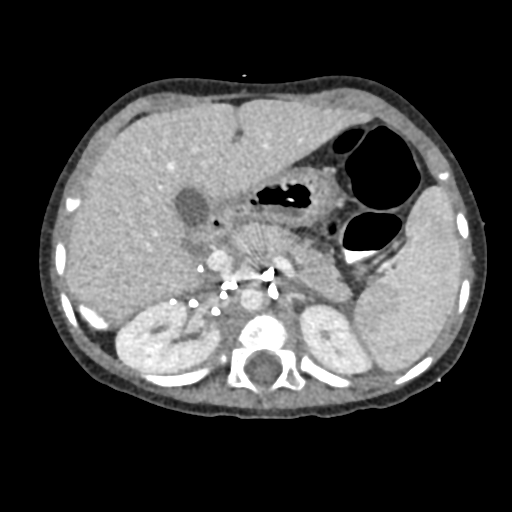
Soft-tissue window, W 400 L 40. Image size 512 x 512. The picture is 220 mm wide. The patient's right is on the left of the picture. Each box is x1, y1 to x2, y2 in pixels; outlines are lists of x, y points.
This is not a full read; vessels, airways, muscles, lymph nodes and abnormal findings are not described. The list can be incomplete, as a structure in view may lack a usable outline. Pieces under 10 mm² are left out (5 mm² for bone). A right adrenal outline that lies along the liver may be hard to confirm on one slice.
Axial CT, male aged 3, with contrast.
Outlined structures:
| Label | Position |
|---|---|
| Liver | outline [257, 100, 351, 109, 368, 112, 371, 117, 344, 127, 229, 200, 218, 201, 195, 185, 180, 185, 173, 193, 172, 206, 177, 218, 187, 228, 184, 244, 195, 256, 202, 279, 191, 292, 161, 297, 118, 324, 109, 322, 89, 305, 75, 305, 65, 278, 70, 231, 86, 182, 107, 144, 120, 131, 152, 114, 208, 104, 228, 104, 239, 108] |
| Large intestine | outline [79, 305, 84, 305, 92, 309, 107, 322, 110, 326, 110, 329, 103, 332, 97, 332, 89, 328, 75, 310, 75, 307]; outline [375, 122, 395, 128, 408, 139, 421, 165, 423, 183, 401, 209, 404, 227, 400, 236, 377, 254, 347, 266, 338, 248, 338, 235, 346, 218, 358, 205, 344, 178, 342, 158, 328, 146, 343, 130] |
| Right kidney | outline [162, 302, 181, 303, 187, 309, 179, 340, 200, 338, 214, 329, 220, 333, 216, 348, 203, 362, 171, 375, 147, 373, 126, 365, 118, 357, 115, 345, 118, 332, 129, 321, 146, 308] |
| Gallbladder | x1=173 y1=186 x2=210 y2=227 |
| Duodenum | outline [253, 186, 261, 192, 265, 201, 267, 208, 266, 220, 251, 220, 238, 223, 223, 237, 209, 243, 192, 243, 186, 240, 189, 229, 201, 228, 208, 222, 214, 204, 229, 202] |
| Pancreas | outline [244, 223, 279, 225, 301, 243, 324, 255, 343, 278, 351, 292, 351, 297, 343, 303, 338, 303, 315, 290, 304, 280, 295, 258, 287, 253, 249, 252, 236, 247, 232, 242, 231, 234, 238, 225] |
| Spinal canal | x1=246 y1=352 x2=281 y2=387 |
| Stomach | outline [294, 167, 323, 168, 333, 175, 338, 185, 339, 198, 334, 208, 324, 218, 309, 225, 272, 221, 265, 196, 258, 184, 273, 174] |
| Left adrenal gland | x1=285 y1=292 x2=304 y2=305 |
| Left kidney | outline [313, 305, 334, 308, 347, 318, 371, 360, 371, 365, 365, 371, 353, 374, 338, 373, 324, 366, 312, 354, 304, 341, 300, 316, 304, 309] |
| Small intestine | x1=320 y1=216 x2=341 y2=240 |
| Spleen | outline [435, 185, 446, 193, 455, 219, 461, 260, 457, 295, 445, 324, 422, 356, 402, 369, 389, 371, 377, 365, 366, 349, 354, 326, 353, 311, 363, 291, 397, 266, 407, 241, 406, 225, 411, 210, 417, 198] |
| Bones | x1=56 y1=244 x2=65 y2=273; x1=62 y1=294 x2=75 y2=325; x1=66 y1=198 x2=79 y2=210; outline [203, 369, 206, 369, 207, 371, 198, 380, 188, 384, 175, 386, 160, 385, 149, 380, 146, 377, 147, 375, 180, 375]; outline [262, 315, 271, 316, 282, 325, 285, 338, 280, 348, 291, 351, 295, 357, 295, 369, 304, 381, 304, 384, 299, 389, 284, 385, 272, 387, 282, 373, 283, 366, 280, 357, 275, 352, 265, 348, 253, 351, 246, 358, 242, 368, 256, 390, 243, 386, 238, 387, 229, 383, 228, 377, 232, 365, 232, 352, 244, 346, 239, 339, 242, 330, 256, 316]; outline [304, 356, 306, 356, 320, 368, 346, 380, 348, 382, 347, 385, 331, 385, 318, 379, 308, 371, 303, 370, 301, 368, 301, 362]; outline [426, 358, 431, 358, 431, 361, 424, 370, 405, 381, 396, 383, 396, 381, 399, 378, 405, 375, 413, 367]; x1=457 y1=214 x2=467 y2=237; x1=459 y1=280 x2=469 y2=311 |
| Skin surface | outline [328, 75, 368, 79, 403, 97, 440, 135, 470, 186, 484, 227, 486, 276, 474, 325, 455, 363, 436, 382, 393, 405, 336, 416, 283, 419, 183, 413, 116, 390, 91, 376, 69, 352, 52, 322, 42, 293, 38, 259, 41, 227, 50, 195, 70, 155, 89, 127, 127, 92, 165, 78, 281, 82] |